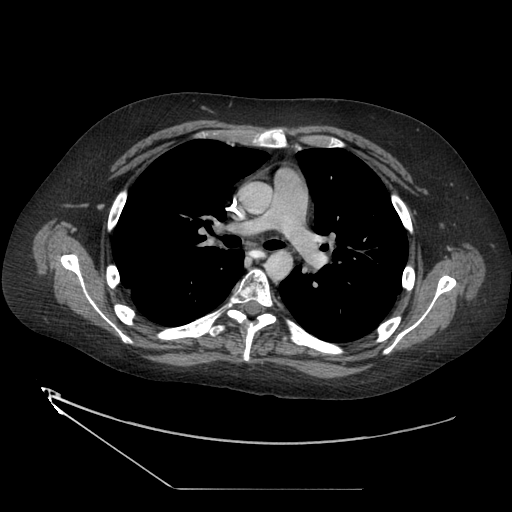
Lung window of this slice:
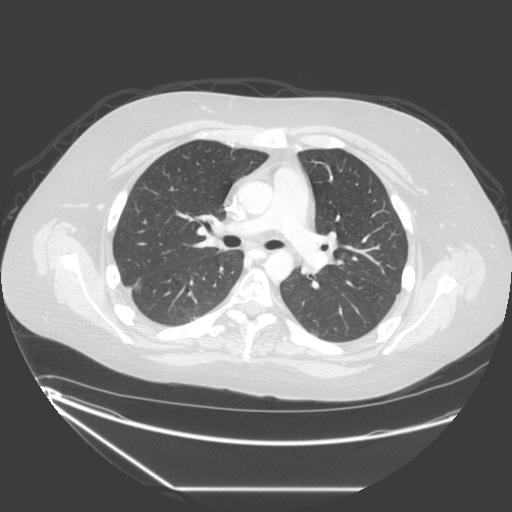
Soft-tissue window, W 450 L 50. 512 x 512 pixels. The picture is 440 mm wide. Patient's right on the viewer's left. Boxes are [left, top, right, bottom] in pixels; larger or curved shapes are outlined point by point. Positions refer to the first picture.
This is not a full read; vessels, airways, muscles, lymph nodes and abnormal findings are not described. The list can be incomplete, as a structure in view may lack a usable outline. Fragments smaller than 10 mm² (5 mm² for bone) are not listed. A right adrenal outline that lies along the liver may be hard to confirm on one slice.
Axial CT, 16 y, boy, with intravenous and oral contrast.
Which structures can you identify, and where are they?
Right lung: outline 191,140 216,140 232,148 259,150 268,157 233,184 223,204 224,219 211,214 198,217 210,226 207,229 202,225 197,229 203,237 195,244 198,248 214,246 228,250 222,240 224,236 236,236 240,240 238,247 243,251 243,269 238,279 225,298 211,310 181,325 163,325 144,315 132,299 132,289 123,285 112,254 112,237 138,177 161,155 with a hole 179,213 188,215 192,219 183,218 178,215
Spinal canal: [244, 300, 260, 315]
Esophagus: [247, 249, 266, 259]
Left lung: [265, 240, 282, 249]; outline 310,148 341,148 366,164 385,187 407,237 407,260 401,272 401,290 384,317 369,332 350,341 327,341 307,331 280,294 280,283 295,268 299,267 307,275 315,274 327,264 342,263 340,259 335,261 332,255 338,246 336,233 330,231 323,235 314,229 314,198 297,156 with a hole 347,245 367,249 375,261 349,250 with a hole 312,281 318,283 316,288 311,286
Bones: outline 65,254 75,254 77,256 81,276 88,295 98,309 123,334 131,340 130,343 123,341 116,330 96,311 88,301 79,283 77,275 71,270 66,269 59,260; [106, 265, 119, 288]; outline 122,192 125,192 125,202 115,224 110,229 108,229 108,217 110,210 116,198; [114, 304, 134, 325]; outline 217,311 219,311 219,314 211,325 213,327 222,326 223,328 215,335 211,335 208,332 206,332 198,337 185,337 171,340 162,339 158,336 161,332 166,329 184,326; [194, 132, 207, 137]; outline 256,269 261,271 267,281 271,305 264,306 256,300 250,299 247,303 243,305 236,302 228,307 227,305 230,302 231,298 234,295 234,292 238,288 242,280 246,275; outline 231,309 240,311 245,315 245,319 239,322 236,319 229,316 227,312; outline 264,313 268,313 274,316 275,321 273,323 265,325 254,332 249,350 249,358 245,360 243,358 243,352 246,346 245,337 247,335 247,330 249,327 248,324 251,323 255,325 258,322 257,317; [250, 129, 285, 147]; outline 288,321 293,322 311,336 323,342 333,344 341,351 336,354 330,354 320,352 308,346 296,344 291,339 292,333; [329, 138, 343, 147]; outline 398,316 400,318 400,321 391,335 383,341 378,341 377,340 379,336 379,326 384,322; outline 443,275 448,275 452,277 456,281 456,284 448,292 440,294 424,318 413,329 406,333 389,352 384,353 384,350 393,343 397,335 413,325 426,311 435,295 437,283; outline 392,196 398,197 405,205 411,220 411,231 403,224 398,212 392,203; [402, 266, 414, 290]
Skin surface: outline 175,92 206,92 246,98 356,100 406,114 432,128 453,147 468,167 510,243 510,289 501,321 472,348 404,387 372,397 342,400 290,399 225,387 145,379 114,369 66,343 27,327 11,311 1,290 1,261 21,211 71,146 95,123 132,102